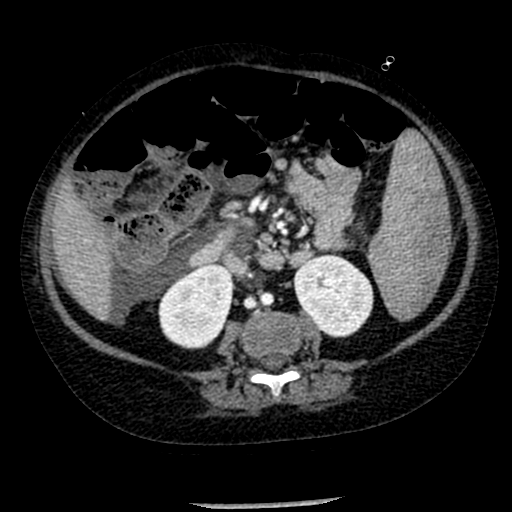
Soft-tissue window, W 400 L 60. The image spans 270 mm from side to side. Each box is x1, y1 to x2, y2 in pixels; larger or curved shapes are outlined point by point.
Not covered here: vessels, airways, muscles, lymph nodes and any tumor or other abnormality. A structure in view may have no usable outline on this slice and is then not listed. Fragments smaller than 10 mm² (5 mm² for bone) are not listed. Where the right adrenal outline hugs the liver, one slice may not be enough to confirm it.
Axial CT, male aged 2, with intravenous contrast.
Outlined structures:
[{"structure": "liver", "location": ["outline [66, 173, 70, 176, 73, 203, 99, 225, 109, 249, 110, 309, 105, 321, 91, 315, 72, 297, 56, 263, 52, 242, 53, 214, 56, 195]"]},
{"structure": "spleen", "location": ["outline [408, 128, 423, 137, 439, 168, 448, 205, 451, 243, 445, 271, 432, 299, 412, 318, 398, 320, 390, 314, 382, 297, 368, 260, 368, 249, 383, 219, 394, 144]"]},
{"structure": "duodenum", "location": ["outline [222, 230, 229, 232, 232, 238, 219, 259, 213, 262, 203, 263, 195, 267, 190, 267, 189, 259, 199, 252, 217, 233]"]},
{"structure": "small bowel", "location": ["outline [223, 66, 271, 70, 326, 80, 341, 86, 341, 122, 365, 149, 360, 164, 362, 179, 353, 203, 356, 217, 346, 227, 357, 244, 355, 249, 316, 251, 297, 267, 291, 268, 286, 263, 277, 271, 265, 270, 251, 257, 247, 261, 247, 273, 240, 277, 235, 277, 223, 265, 223, 255, 234, 238, 226, 228, 226, 222, 232, 219, 251, 218, 257, 223, 250, 249, 254, 255, 275, 250, 295, 254, 308, 247, 313, 240, 314, 219, 304, 211, 299, 197, 285, 190, 286, 172, 290, 161, 298, 158, 316, 178, 325, 178, 313, 161, 315, 156, 323, 156, 325, 151, 319, 145, 298, 137, 267, 143, 274, 157, 273, 163, 265, 178, 255, 187, 245, 192, 233, 192, 225, 186, 216, 171, 213, 157, 187, 121, 191, 76, 205, 69]"]},
{"structure": "large bowel", "location": ["outline [182, 75, 188, 77, 187, 127, 211, 158, 210, 165, 202, 171, 211, 185, 211, 195, 200, 213, 167, 240, 168, 252, 161, 262, 141, 268, 126, 268, 115, 258, 108, 228, 91, 215, 84, 202, 74, 198, 72, 166, 85, 142, 115, 112, 145, 92] with a hole [146, 161, 157, 164, 171, 176, 172, 181, 150, 206, 118, 213, 113, 201, 123, 195, 137, 169]", "outline [349, 86, 356, 86, 372, 92, 404, 112, 406, 125, 387, 149, 383, 151, 369, 150, 361, 138, 346, 124, 343, 117, 343, 90]"]},
{"structure": "right kidney", "location": ["outline [206, 264, 218, 264, 231, 275, 232, 295, 229, 311, 223, 327, 209, 344, 187, 349, 164, 335, 159, 320, 159, 304, 173, 284]"]},
{"structure": "left kidney", "location": ["outline [324, 255, 347, 260, 371, 285, 372, 306, 369, 314, 359, 328, 347, 335, 333, 336, 325, 333, 301, 305, 296, 294, 296, 271, 312, 258]"]},
{"structure": "bone", "location": ["outline [289, 371, 294, 371, 299, 376, 295, 379, 286, 381, 281, 386, 281, 392, 277, 397, 273, 396, 270, 391, 269, 385, 265, 383, 254, 382, 251, 380, 251, 377, 255, 374, 261, 373, 278, 376]"]},
{"structure": "body surface (skin)", "location": ["outline [218, 43, 254, 43, 286, 52, 330, 54, 383, 73, 444, 125, 479, 174, 489, 198, 497, 234, 498, 276, 491, 314, 481, 342, 462, 373, 441, 393, 407, 415, 371, 429, 310, 440, 233, 447, 157, 443, 125, 433, 92, 412, 67, 386, 40, 343, 22, 290, 19, 251, 26, 208, 48, 160, 78, 119, 120, 81, 175, 52]"]}]